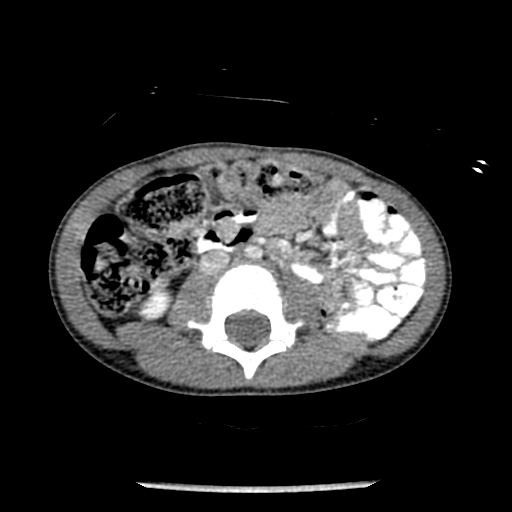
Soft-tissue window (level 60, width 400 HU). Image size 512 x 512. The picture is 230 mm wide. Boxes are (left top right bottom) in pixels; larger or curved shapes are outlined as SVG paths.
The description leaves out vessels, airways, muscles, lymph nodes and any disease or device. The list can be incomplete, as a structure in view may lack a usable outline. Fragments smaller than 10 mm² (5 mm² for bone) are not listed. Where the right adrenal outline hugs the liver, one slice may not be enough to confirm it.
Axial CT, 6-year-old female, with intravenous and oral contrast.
Anatomy:
Small intestine: outline M314 173L333 176L376 193L399 212L419 241L423 255L421 294L408 315L375 343H366L357 337L317 333L316 324L320 320L333 319L346 307V288L334 280L313 283L293 271L294 250L286 239L250 235L237 238L227 249L201 252L195 247V225L207 213L226 207L272 202L294 190L308 174Z
Large intestine: outline M255 158H268L296 167L301 172L298 178L300 186L268 203L231 204L209 210L194 226L191 263L118 317H104L93 309L86 294L82 266L87 236L103 213L165 174L209 162Z; (317 281 344 318)
Right kidney: (142 291 169 318)
Skeleton: outline M245 264L258 265L271 274L282 300L284 320L288 324L301 322L294 331L293 343L284 351L264 358L250 378L245 376L244 368L236 359L211 348L207 349L202 343L203 332L198 327L188 326L190 320L202 325L210 321L212 296L219 280L228 270Z with a hole M244 308H252L266 315L271 324V340L252 353L242 351L230 343L224 331L225 318Z
Outer skin contour: outline M202 142L323 150L353 160L410 192L437 224L447 246L451 266L447 306L425 345L405 363L376 378L336 389L291 395L204 396L165 391L130 379L88 354L64 326L50 291L49 255L62 218L88 187L109 172L172 148Z